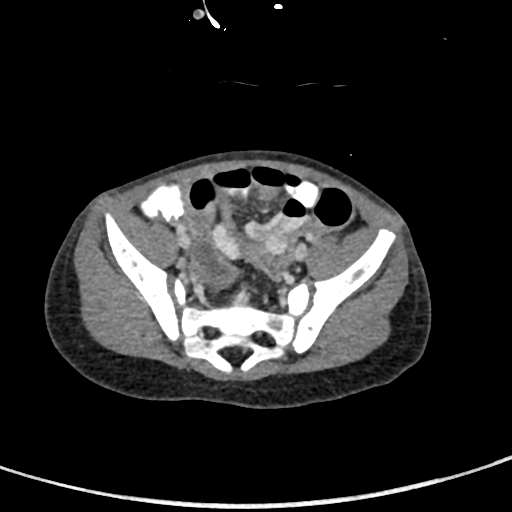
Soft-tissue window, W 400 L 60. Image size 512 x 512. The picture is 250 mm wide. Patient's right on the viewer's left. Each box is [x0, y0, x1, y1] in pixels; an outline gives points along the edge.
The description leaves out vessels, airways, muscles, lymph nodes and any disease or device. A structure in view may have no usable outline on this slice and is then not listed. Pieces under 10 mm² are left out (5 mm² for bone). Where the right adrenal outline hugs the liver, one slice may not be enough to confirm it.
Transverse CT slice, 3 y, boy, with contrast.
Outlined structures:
Large intestine at outline 202,175 208,176 232,202 233,216 244,234 278,256 288,249 293,232 312,219 312,207 322,187 343,188 353,200 355,212 340,229 320,236 306,231 296,248 294,262 273,273 263,266 250,264 244,258 240,244 223,224 218,207 211,230 213,245 223,259 241,268 243,273 229,288 208,291 189,267 191,238 186,228 184,195 160,198 153,219 147,217 140,206 156,186. Small intestine: outline 163,198 169,198 173,200 180,199 182,201 183,220 180,224 169,223 158,218 158,202; outline 248,165 265,165 284,170 317,186 318,194 310,208 311,218 291,232 287,248 281,254 251,238 245,229 249,220 265,222 272,212 260,211 251,200 236,201 230,198 209,175; outline 218,221 239,245 241,254 240,259 226,259 218,251 213,236 214,224. The bones are at outline 107,216 113,219 126,239 150,263 164,272 167,292 172,300 177,320 178,335 174,339 170,338 163,330 149,304 118,263 108,238; [175, 282, 185, 302]; outline 301,284 307,288 307,304 303,312 293,318 293,334 281,347 278,356 263,359 244,369 243,364 253,353 252,346 250,344 246,347 238,342 228,344 217,350 230,366 228,371 224,371 206,359 188,354 186,336 182,329 185,309 205,312 242,306 276,316 286,316 290,312 288,295 with a hole 202,325 217,327 223,334 216,340 206,339 201,331 with a hole 259,329 268,331 278,346 269,350 255,345 249,336; outline 381,230 391,232 394,237 379,266 334,308 313,342 305,350 297,351 293,342 302,317 313,304 316,283 337,276 346,270 368,250. Skin surface at outline 244,150 289,152 322,162 380,196 403,219 421,261 431,302 429,335 419,358 398,377 377,387 330,401 281,409 256,409 212,401 140,399 117,393 79,373 52,342 44,317 44,294 50,269 76,217 99,194 121,184 200,156.